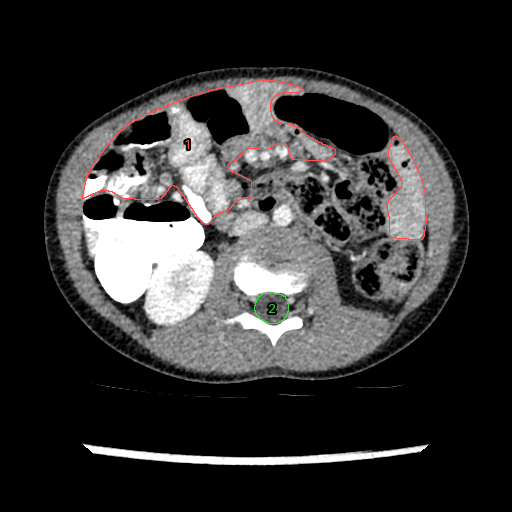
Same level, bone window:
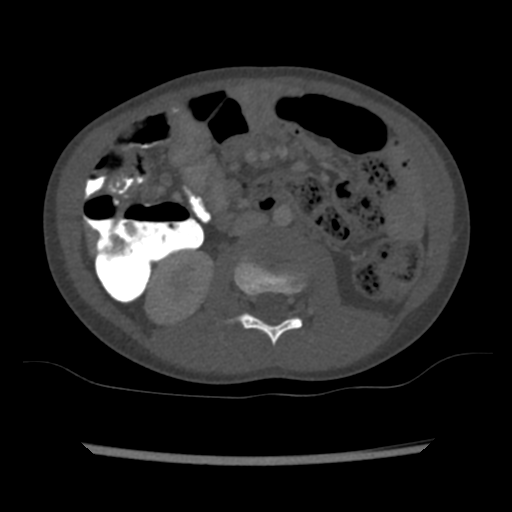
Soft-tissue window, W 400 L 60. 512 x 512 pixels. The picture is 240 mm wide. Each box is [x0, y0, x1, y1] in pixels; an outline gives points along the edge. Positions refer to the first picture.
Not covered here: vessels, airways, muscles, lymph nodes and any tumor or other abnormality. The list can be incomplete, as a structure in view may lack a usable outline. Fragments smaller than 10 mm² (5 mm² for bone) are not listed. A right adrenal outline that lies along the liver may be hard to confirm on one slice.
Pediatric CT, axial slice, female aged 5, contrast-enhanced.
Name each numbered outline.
1: small intestine
2: spinal canal
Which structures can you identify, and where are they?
Large intestine: outline 99,193 110,193 126,201 176,200 185,205 203,227 205,240 198,249 174,253 161,260 143,293 130,303 120,303 104,290 96,276 95,236 82,216 82,202; outline 304,92 320,92 361,104 378,113 389,126 386,154 399,186 385,203 387,235 392,239 420,242 425,256 421,275 397,304 369,300 361,296 351,283 351,266 369,253 370,238 339,246 307,223 288,201 277,204 269,212 254,206 254,180 266,172 290,170 299,175 314,172 330,187 337,178 347,176 356,167 353,155 294,123 275,118 272,103 278,96
Liver: [82, 221, 94, 258]
Small intestine: outline 258,80 274,80 303,89 277,94 270,103 271,114 278,122 292,124 334,148 335,154 331,158 292,159 284,143 268,149 246,149 227,166 251,180 250,198 236,201 208,224 196,216 173,185 158,199 121,198 107,190 82,198 91,166 113,137 130,122 201,92; outline 395,135 407,148 423,183 426,222 422,239 396,238 389,235 389,217 386,205 401,186 400,178 388,157 388,149 392,137
Right kidney: outline 198,251 208,254 214,265 214,274 205,301 196,312 178,323 159,325 152,322 144,311 144,302 156,268 171,256
Duodenum: [214, 211, 238, 233]
Spinal canal: [254, 292, 288, 323]
Bones: outline 243,313 248,313 265,323 274,326 288,318 297,317 301,320 301,325 296,329 291,329 284,332 275,342 272,342 261,331 254,328 246,328 238,321 233,320; [234, 257, 303, 295]
Skin surface: outline 233,67 308,68 366,86 399,103 427,124 457,167 467,202 469,235 465,260 455,286 441,311 415,340 363,371 327,380 268,378 230,384 200,383 172,377 126,357 101,340 74,312 54,279 44,237 45,199 54,168 72,140 102,115 153,88 192,74